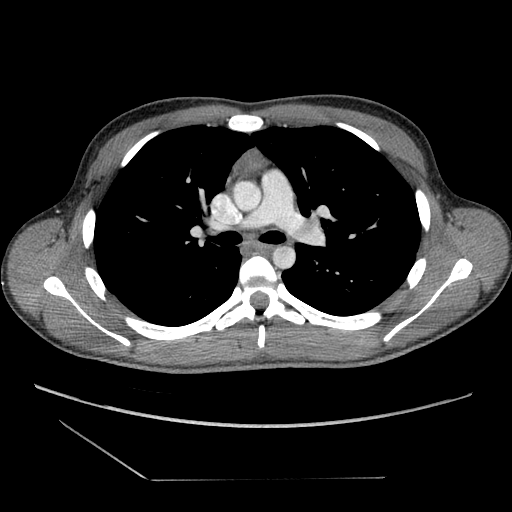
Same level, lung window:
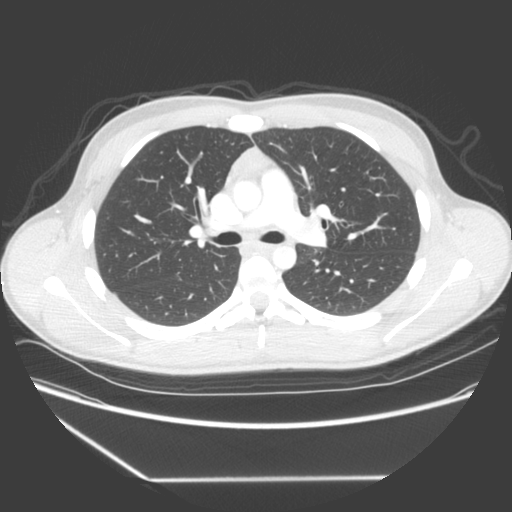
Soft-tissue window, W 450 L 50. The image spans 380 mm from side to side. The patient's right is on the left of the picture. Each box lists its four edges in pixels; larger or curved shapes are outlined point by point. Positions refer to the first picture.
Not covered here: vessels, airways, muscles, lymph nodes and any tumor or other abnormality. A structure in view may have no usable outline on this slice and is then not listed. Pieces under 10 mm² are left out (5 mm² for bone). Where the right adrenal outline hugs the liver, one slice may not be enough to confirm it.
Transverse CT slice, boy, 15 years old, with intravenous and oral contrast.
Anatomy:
| Structure | Location |
|---|---|
| Right lung | outline (188, 126) (226, 128) (248, 136) (254, 133) (254, 145) (231, 165) (221, 190) (208, 200) (205, 190) (197, 188) (201, 220) (189, 229) (189, 235) (201, 248) (207, 242) (213, 244) (211, 238) (214, 236) (236, 232) (241, 238) (235, 244) (241, 260) (237, 280) (223, 302) (189, 323) (162, 325) (135, 313) (104, 283) (94, 250) (96, 215) (120, 171) (145, 144) (165, 132) with a hole (190, 166) (192, 180) (187, 184) (185, 178) with a hole (136, 215) (140, 215) (149, 221) (147, 223) (141, 222) (135, 216); about 117.9 cm² on this slice |
| Thymus | outline (254, 147) (261, 153) (269, 163) (266, 166) (259, 169) (233, 173) (233, 169) (237, 161) (247, 151); about 3.2 cm² on this slice |
| Spinal canal | left=250, top=292, right=268, bottom=308 |
| Esophagus | left=254, top=243, right=273, bottom=258; about 1.2 cm² on this slice |
| Left lung | outline (315, 126) (344, 130) (378, 152) (410, 188) (419, 219) (419, 243) (405, 278) (376, 305) (351, 315) (335, 315) (317, 309) (293, 295) (282, 278) (282, 273) (296, 262) (297, 244) (324, 248) (326, 234) (322, 221) (335, 223) (338, 219) (324, 203) (310, 208) (308, 215) (301, 213) (298, 196) (288, 176) (264, 152) (264, 131) with a hole (301, 166) (308, 176) (307, 183) (301, 174) with a hole (376, 220) (378, 221) (377, 228) (364, 230) with a hole (354, 232) (358, 234) (349, 240) (347, 236); about 106.1 cm² on this slice |
| Skeleton | outline (51, 276) (54, 276) (60, 280) (66, 291) (92, 320) (104, 329) (127, 339) (129, 345) (124, 345) (114, 337) (108, 335) (94, 325) (80, 313) (78, 309) (67, 298) (50, 293) (43, 286) (43, 283); left=82, top=211, right=95, bottom=246; outline (87, 268) (91, 268) (99, 276) (104, 287) (103, 299) (95, 293) (89, 284) (85, 275) (85, 271); outline (153, 132) (157, 133) (148, 139) (123, 165) (122, 161) (128, 151) (141, 139); outline (279, 284) (298, 300) (325, 314) (348, 317) (375, 312) (379, 319) (366, 328) (342, 330) (313, 324) (307, 318) (302, 324) (298, 324) (283, 318) (278, 313) (268, 317) (264, 312) (269, 304) (269, 296) (261, 290) (256, 290) (249, 297) (250, 305) (254, 309) (253, 318) (244, 316) (220, 330) (213, 325) (208, 331) (183, 338) (156, 340) (139, 333) (127, 322) (127, 318) (132, 318) (157, 326) (185, 326) (200, 320) (226, 302) (237, 287) (242, 292) (246, 287) (261, 286) (275, 290) with a hole (279, 297) (300, 313) (285, 312) (284, 306) (278, 301) with a hole (240, 300) (242, 303) (239, 306) (230, 312) (227, 311); left=229, top=115, right=262, bottom=131; left=240, top=256, right=276, bottom=282; left=257, top=326, right=265, bottom=347; outline (339, 123) (346, 124) (367, 134) (375, 141) (378, 148) (374, 148) (356, 134) (340, 127) (338, 125); outline (461, 258) (466, 259) (472, 265) (472, 268) (467, 277) (454, 280) (447, 285) (428, 307) (398, 330) (387, 341) (385, 341) (385, 336) (398, 324) (415, 315) (422, 309) (431, 299) (431, 297) (448, 279) (456, 262); outline (420, 259) (423, 259) (425, 261) (424, 271) (418, 282) (413, 287) (410, 287) (410, 283) (407, 278) (408, 275) (414, 264); left=416, top=191, right=430, bottom=229 |
| Outer skin contour | outline (313, 94) (365, 98) (405, 116) (425, 136) (447, 186) (459, 196) (491, 209) (507, 224) (511, 240) (510, 278) (493, 301) (471, 320) (426, 345) (372, 365) (161, 373) (68, 353) (43, 339) (14, 312) (1, 290) (2, 255) (27, 221) (66, 194) (88, 145) (113, 119) (133, 108) (165, 98) (206, 96) (257, 102) |